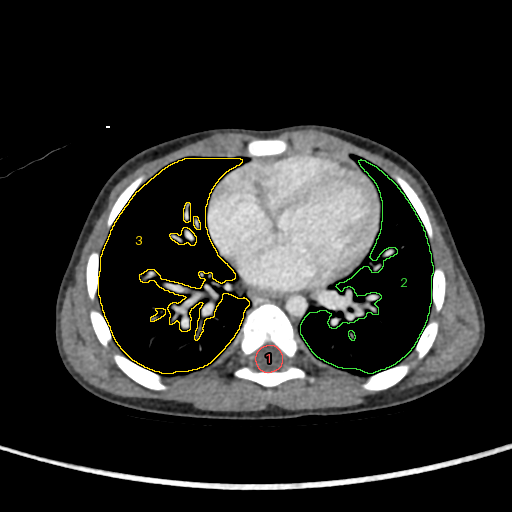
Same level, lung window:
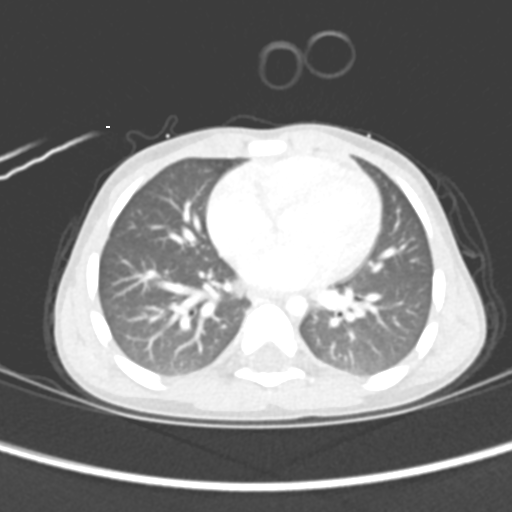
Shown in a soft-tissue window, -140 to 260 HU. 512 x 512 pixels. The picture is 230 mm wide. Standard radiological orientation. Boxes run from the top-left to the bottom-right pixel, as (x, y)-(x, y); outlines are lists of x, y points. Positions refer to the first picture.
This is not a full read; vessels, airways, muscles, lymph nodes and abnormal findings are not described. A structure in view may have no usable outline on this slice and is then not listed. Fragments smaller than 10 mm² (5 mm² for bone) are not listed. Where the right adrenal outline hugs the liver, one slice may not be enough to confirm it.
Transverse CT slice, 2-year-old boy, contrast given.
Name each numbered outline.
1: spinal canal
2: left lung
3: right lung
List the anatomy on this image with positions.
Right lung: outline (184, 158) (242, 159) (239, 165) (218, 180) (205, 207) (209, 238) (217, 254) (235, 273) (235, 278) (220, 283) (212, 278) (210, 272) (200, 271) (199, 276) (205, 279) (200, 288) (161, 279) (153, 269) (140, 274) (139, 278) (143, 282) (154, 280) (165, 290) (186, 297) (167, 308) (169, 323) (177, 320) (182, 331) (190, 328) (191, 308) (203, 303) (199, 309) (196, 340) (203, 330) (204, 320) (214, 315) (223, 293) (244, 297) (249, 305) (234, 337) (210, 363) (188, 371) (161, 373) (132, 360) (115, 341) (98, 295) (100, 256) (114, 222) (135, 192) (162, 169) with a hole (184, 227) (196, 237) (193, 245) (188, 242) (179, 244) (170, 237) (171, 233) (180, 235)
Heart: outline (283, 155) (314, 156) (343, 163) (370, 181) (378, 200) (377, 228) (364, 256) (337, 279) (306, 289) (274, 288) (248, 281) (219, 250) (208, 228) (210, 200) (224, 177) (250, 162)
Esophagus: (248, 288)-(283, 298)
Spinal canal: outline (266, 345) (276, 346) (282, 354) (281, 366) (278, 369) (271, 372) (264, 372) (260, 370) (255, 361) (257, 351) (261, 347)
Left lung: outline (360, 159) (376, 166) (404, 194) (423, 226) (433, 265) (429, 313) (417, 341) (395, 364) (373, 373) (337, 367) (320, 359) (300, 334) (300, 324) (309, 312) (326, 310) (331, 313) (327, 322) (332, 328) (342, 322) (363, 318) (367, 312) (378, 313) (374, 304) (381, 297) (378, 293) (357, 296) (349, 286) (342, 291) (335, 286) (363, 266) (377, 272) (383, 260) (397, 252) (394, 247) (389, 247) (376, 260) (369, 257) (381, 228) (382, 201) (376, 184) (360, 166)
Thymus: (317, 151)-(354, 165)
Skeleton: (86, 254)-(98, 298); (91, 312)-(110, 345); outline (139, 178) (141, 178) (141, 181) (112, 222) (108, 224) (110, 213) (118, 198) (131, 184); outline (116, 356) (121, 356) (155, 374) (158, 377) (158, 381) (164, 388) (153, 389) (138, 383) (118, 365) (115, 360); outline (244, 368) (247, 368) (253, 373) (284, 372) (290, 368) (296, 368) (303, 372) (303, 377) (291, 378) (277, 385) (266, 386) (256, 381) (239, 377) (236, 375) (236, 372) (238, 370); outline (264, 304) (272, 304) (276, 306) (289, 321) (293, 332) (293, 339) (296, 344) (296, 349) (293, 355) (289, 356) (270, 339) (265, 340) (250, 353) (247, 354) (242, 349) (242, 341) (244, 338) (243, 328) (248, 316); outline (267, 140) (278, 140) (283, 142) (285, 144) (284, 150) (279, 153) (269, 155) (254, 155) (250, 152) (249, 146) (252, 142); outline (399, 366) (406, 366) (407, 371) (393, 385) (384, 389) (377, 390) (367, 389) (364, 386) (373, 376); outline (398, 178) (403, 180) (413, 190) (421, 202) (431, 226) (431, 235) (428, 233) (416, 209) (399, 183) (397, 179); (416, 323)-(437, 357); (433, 270)-(445, 309)
Outer skin contour: outline (297, 125) (328, 126) (371, 140) (401, 156) (425, 180) (481, 304) (483, 337) (470, 363) (441, 387) (407, 403) (352, 414) (293, 419) (242, 421) (149, 413) (112, 403) (83, 387) (66, 368) (58, 349) (56, 303) (84, 223) (111, 176) (137, 154) (183, 136) (215, 129) (266, 130)